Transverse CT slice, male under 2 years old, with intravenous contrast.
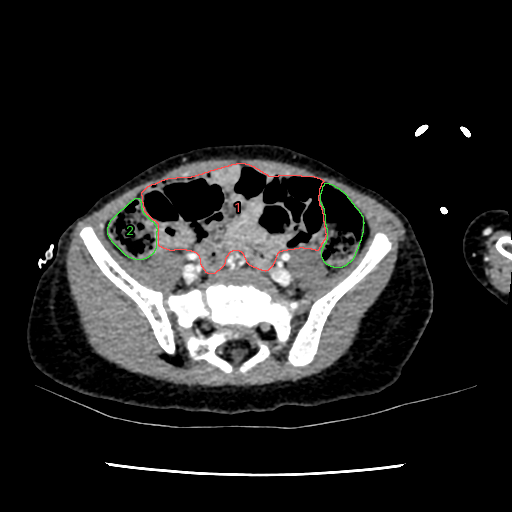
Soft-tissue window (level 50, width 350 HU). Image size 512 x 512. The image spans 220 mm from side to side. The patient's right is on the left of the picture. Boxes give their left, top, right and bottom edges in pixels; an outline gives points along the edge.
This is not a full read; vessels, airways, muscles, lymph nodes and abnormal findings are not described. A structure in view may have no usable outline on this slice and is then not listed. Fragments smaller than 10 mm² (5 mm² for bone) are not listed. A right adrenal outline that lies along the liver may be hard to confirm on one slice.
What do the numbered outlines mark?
1: small intestine
2: large intestine
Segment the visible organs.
[{"structure": "large intestine", "location": ["left=107, top=198, right=157, bottom=259", "outline (324, 183) (332, 184) (343, 191) (363, 216) (363, 232) (358, 248) (353, 259) (342, 267) (330, 266) (321, 257) (321, 250) (327, 238) (324, 209) (320, 202) (320, 193)"]},
{"structure": "small intestine", "location": ["outline (236, 163) (249, 164) (269, 176) (314, 176) (324, 181) (318, 199) (326, 235) (318, 250) (300, 247) (280, 251) (273, 265) (265, 271) (249, 265) (240, 251) (233, 250) (219, 270) (207, 273) (195, 252) (169, 250) (158, 245) (158, 224) (144, 211) (141, 192) (167, 178) (190, 177)"]},
{"structure": "bones", "location": ["outline (85, 228) (93, 231) (112, 259) (130, 278) (143, 288) (161, 296) (173, 336) (172, 351) (168, 352) (160, 345) (150, 322) (141, 308) (98, 266) (81, 236) (81, 232)", "outline (215, 285) (250, 286) (268, 295) (273, 303) (283, 306) (289, 314) (287, 337) (281, 340) (275, 327) (266, 321) (252, 325) (219, 323) (209, 314) (198, 316) (186, 327) (181, 325) (177, 314) (168, 305) (168, 301) (195, 290) (203, 294)", "outline (216, 334) (220, 334) (223, 337) (223, 340) (215, 348) (214, 352) (220, 359) (229, 365) (230, 369) (228, 371) (223, 370) (205, 359) (195, 357) (188, 347) (188, 342) (192, 338) (207, 339)", "left=242, top=346, right=268, bottom=370", "outline (378, 234) (382, 234) (387, 238) (390, 244) (389, 250) (334, 304) (323, 324) (312, 359) (304, 365) (293, 364) (289, 359) (290, 351) (299, 332) (307, 321) (313, 305) (342, 282) (360, 264)", "left=496, top=236, right=511, bottom=258"]},
{"structure": "skin surface", "location": ["outline (234, 144) (267, 144) (298, 152) (383, 197) (405, 217) (423, 253) (433, 301) (421, 338) (397, 378) (380, 391) (335, 403) (285, 407) (243, 415) (216, 415) (146, 409) (95, 399) (71, 391) (47, 377) (32, 359) (26, 332) (36, 287) (43, 270) (60, 250) (62, 236) (68, 227) (101, 198) (155, 164) (198, 148)", "outline (490, 212) (497, 212) (510, 217) (508, 221) (511, 235) (511, 282) (510, 292) (507, 293) (496, 293) (485, 287) (470, 269) (464, 253) (464, 240) (470, 225) (478, 217)"]}]